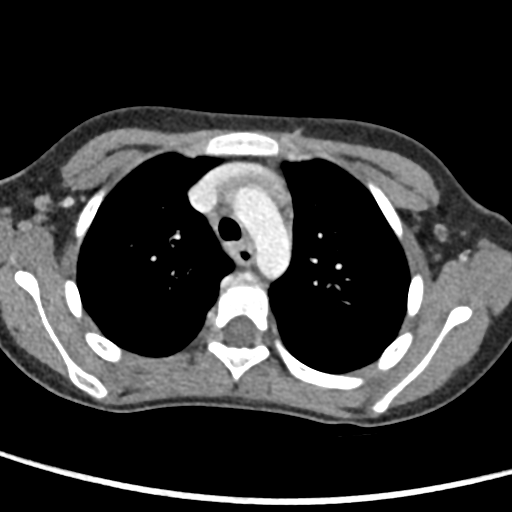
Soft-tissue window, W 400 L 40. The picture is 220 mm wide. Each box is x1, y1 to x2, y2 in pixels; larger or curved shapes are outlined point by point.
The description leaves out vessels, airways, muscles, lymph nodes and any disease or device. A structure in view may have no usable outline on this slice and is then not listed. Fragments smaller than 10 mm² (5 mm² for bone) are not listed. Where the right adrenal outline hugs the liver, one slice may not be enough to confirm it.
Axial CT image, 6 y, girl, with contrast.
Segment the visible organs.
- Spinal canal: x1=224 y1=317 x2=254 y2=347
- Right lung: outline [165, 154, 176, 154, 186, 160, 208, 158, 214, 162, 187, 187, 185, 196, 189, 205, 205, 219, 219, 250, 231, 261, 232, 267, 219, 280, 215, 300, 205, 312, 195, 335, 167, 355, 145, 355, 114, 342, 88, 312, 78, 287, 78, 263, 84, 241, 106, 199, 137, 168] with a hole [176, 228, 183, 232, 182, 238, 171, 248, 167, 238]; 38.6 cm²
- Left lung: outline [314, 160, 336, 166, 366, 190, 395, 238, 409, 278, 405, 310, 393, 338, 374, 359, 346, 371, 323, 371, 295, 356, 282, 338, 270, 302, 270, 289, 288, 271, 294, 253, 294, 199, 284, 165] with a hole [328, 281, 338, 283, 342, 287, 342, 298, 353, 304, 347, 306, 340, 302, 336, 310, 339, 293, 333, 287, 325, 288]; 37.8 cm²
- Thymus: outline [246, 174, 255, 174, 262, 176, 277, 183, 285, 193, 285, 203, 282, 204, 264, 186, 256, 181, 251, 181, 234, 187, 226, 186, 226, 181, 228, 179]; 1.2 cm²
- Esophagus: x1=231 y1=243 x2=255 y2=265
- Bones: outline [18, 271, 27, 272, 34, 277, 38, 285, 39, 298, 43, 313, 57, 340, 68, 357, 81, 370, 93, 376, 104, 387, 106, 390, 105, 395, 97, 397, 79, 387, 72, 381, 69, 375, 68, 367, 42, 321, 42, 317, 34, 298, 15, 280, 14, 276]; x1=65 y1=281 x2=81 y2=317; x1=76 y1=194 x2=102 y2=236; outline [88, 333, 97, 334, 115, 345, 120, 351, 119, 358, 115, 361, 111, 361, 103, 358, 96, 353, 86, 340, 86, 335]; x1=206 y1=133 x2=277 y2=154; outline [214, 341, 228, 348, 238, 349, 254, 349, 257, 346, 262, 345, 267, 349, 268, 354, 263, 359, 251, 365, 236, 379, 233, 376, 230, 369, 208, 348, 209, 344]; x1=215 y1=285 x2=267 y2=330; outline [277, 343, 296, 360, 313, 370, 336, 376, 358, 378, 361, 380, 361, 383, 349, 389, 343, 389, 335, 387, 324, 387, 304, 381, 291, 372, 284, 361, 277, 346]; outline [370, 185, 377, 188, 385, 196, 393, 208, 401, 226, 401, 233, 399, 235, 392, 227, 382, 211, 370, 189]; outline [460, 306, 468, 307, 471, 310, 470, 316, 466, 320, 453, 326, 442, 337, 424, 368, 391, 399, 382, 411, 376, 411, 374, 409, 374, 406, 387, 393, 397, 386, 421, 362, 440, 335, 451, 311]; outline [405, 333, 408, 333, 411, 336, 411, 341, 404, 354, 392, 366, 386, 369, 381, 369, 379, 367, 379, 362, 383, 353, 395, 340]; x1=408 y1=276 x2=423 y2=315
- Skin surface: outline [132, 106, 343, 118, 384, 126, 416, 140, 430, 150, 476, 199, 510, 217, 510, 350, 473, 385, 445, 405, 406, 421, 375, 427, 325, 424, 277, 413, 222, 407, 184, 406, 109, 412, 75, 403, 47, 390, 1, 355, 1, 176, 27, 165, 82, 122, 104, 112]